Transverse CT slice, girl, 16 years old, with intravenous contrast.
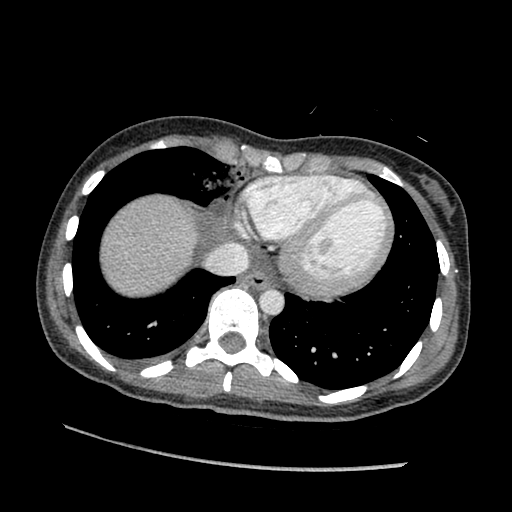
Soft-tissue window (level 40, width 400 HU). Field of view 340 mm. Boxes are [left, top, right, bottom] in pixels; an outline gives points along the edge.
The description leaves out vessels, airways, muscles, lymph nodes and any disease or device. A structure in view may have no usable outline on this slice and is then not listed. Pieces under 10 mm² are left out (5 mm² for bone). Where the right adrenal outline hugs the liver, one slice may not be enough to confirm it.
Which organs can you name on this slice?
Right lung, liver, spinal canal, heart, esophagus, left lung and left breast.
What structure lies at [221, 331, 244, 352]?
Spinal canal.
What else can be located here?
- Right lung: outline 178,146 200,150 222,164 222,174 208,179 205,184 215,194 214,197 206,205 200,205 172,194 154,192 128,201 113,214 103,229 98,246 102,277 116,294 129,299 162,294 194,269 231,277 233,281 211,295 203,321 180,345 150,357 120,357 102,349 90,338 76,308 72,251 80,216 90,193 113,168 141,152
- Liver: outline 152,194 175,197 190,210 198,230 194,261 166,288 146,296 129,296 113,288 104,276 100,261 102,238 119,210
- Heart: outline 286,173 348,176 367,184 381,196 392,217 393,236 381,265 366,282 338,295 303,295 293,290 280,274 278,253 272,242 245,239 236,231 231,213 237,191 256,176
- Esophagus: [243, 268, 271, 291]
- Left lung: outline 370,175 398,186 413,201 433,239 439,265 433,302 425,326 398,365 358,385 324,387 303,379 276,354 270,339 270,325 286,307 288,294 303,302 346,304 345,297 365,288 384,267 394,245 396,223 386,198 369,179 with a hole 331,351 338,353 336,360 331,358
- Left breast: outline 366,142 382,144 408,154 432,168 450,184 459,198 466,219 466,237 460,245 455,245 449,240 433,208 410,181 386,163 375,157 367,156 362,151 362,146
- Bones: [62, 264, 72, 295]; [66, 216, 78, 239]; outline 78,326 83,329 92,343 98,349 102,357 113,368 113,370 103,366 87,352 77,336 76,328; outline 99,171 103,172 103,175 100,180 88,193 83,193 82,190 85,183 91,176; [141, 361, 172, 377]; [153, 141, 165, 147]; outline 236,288 248,294 257,308 258,330 255,347 272,361 277,359 285,364 297,377 296,382 288,381 274,368 271,369 269,375 264,376 255,366 247,362 230,365 215,358 207,358 191,367 186,365 188,352 194,347 203,349 211,340 208,323 213,301 222,292 with a hole 228,330 238,331 246,340 246,346 234,354 226,353 217,343 217,339; [223, 372, 231, 391]; [264, 156, 281, 172]; outline 359,386 365,387 364,392 356,398 350,400 335,403 327,403 319,398 320,396 326,396 337,391; [380, 168, 401, 185]; outline 418,342 421,342 421,349 415,361 406,371 401,375 395,377 394,376 399,371 403,361; [430, 298, 442, 331]; [437, 241, 449, 274]
- Skin surface: outline 166,116 215,118 273,138 363,138 406,152 438,172 454,189 463,206 469,252 471,294 467,339 463,354 451,374 432,392 407,405 345,423 306,423 147,403 91,381 66,365 46,339 36,302 38,257 54,208 73,174 100,144 134,124